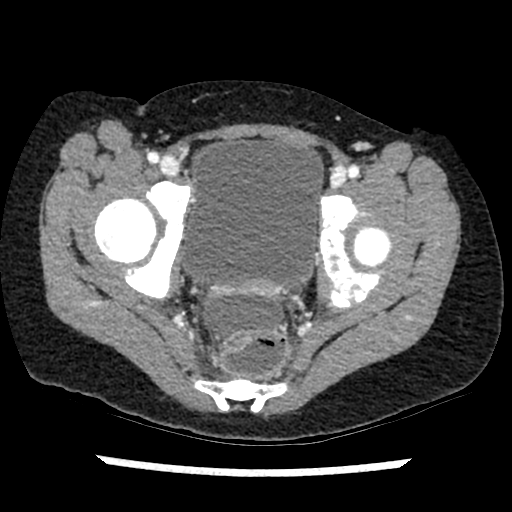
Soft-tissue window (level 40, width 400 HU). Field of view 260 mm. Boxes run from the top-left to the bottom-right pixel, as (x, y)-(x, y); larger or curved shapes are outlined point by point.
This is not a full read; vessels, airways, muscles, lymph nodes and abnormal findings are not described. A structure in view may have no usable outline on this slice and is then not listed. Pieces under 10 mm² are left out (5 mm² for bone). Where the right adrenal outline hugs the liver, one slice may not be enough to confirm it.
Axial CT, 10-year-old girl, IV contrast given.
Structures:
Right femoral head: outline (119, 198) (135, 198) (141, 201) (151, 211) (155, 220) (151, 250) (139, 261) (131, 263) (116, 261) (105, 255) (96, 243) (95, 224) (99, 214) (108, 203)
Urinary bladder: outline (225, 141) (278, 142) (314, 150) (319, 156) (322, 175) (315, 206) (313, 265) (310, 277) (301, 286) (205, 285) (186, 272) (183, 248) (194, 206) (198, 158) (207, 146)
Uterus and cervix: (212, 287)-(281, 299)
Rectum: outline (246, 330) (275, 332) (287, 339) (290, 353) (278, 371) (267, 377) (245, 378) (231, 374) (223, 368) (222, 346) (224, 342) (228, 338)
Left femoral head: (354, 226)-(391, 267)
Other bones: outline (163, 181) (189, 186) (190, 196) (181, 222) (183, 225) (182, 237) (170, 269) (169, 287) (166, 294) (158, 298) (133, 288) (125, 280) (125, 277) (129, 269) (132, 274) (134, 268) (142, 267) (148, 263) (158, 242) (165, 235) (168, 222) (146, 197) (146, 193) (154, 185); outline (238, 379) (248, 380) (255, 384) (264, 384) (267, 386) (284, 384) (286, 389) (280, 395) (266, 399) (261, 408) (255, 412) (251, 409) (251, 406) (256, 399) (254, 397) (243, 400) (226, 397) (224, 399) (229, 407) (226, 410) (222, 410) (218, 407) (215, 400) (209, 394) (195, 387) (195, 383) (199, 380) (225, 383); outline (332, 195) (348, 197) (357, 211) (347, 226) (339, 231) (344, 237) (343, 250) (350, 267) (356, 273) (379, 276) (378, 282) (367, 292) (364, 299) (357, 302) (351, 297) (348, 299) (350, 304) (346, 307) (339, 307) (332, 302) (331, 293) (336, 288) (326, 272) (320, 248) (321, 232) (324, 228) (321, 199) (324, 196)
Skin surface: outline (213, 80) (269, 81) (305, 88) (385, 124) (438, 134) (458, 151) (487, 205) (499, 248) (504, 289) (501, 323) (493, 349) (480, 373) (467, 386) (436, 401) (340, 433) (291, 441) (242, 441) (206, 437) (157, 425) (94, 399) (44, 384) (30, 373) (1, 300) (1, 211) (22, 153) (42, 116) (56, 99) (69, 92) (88, 90) (144, 99) (177, 86)